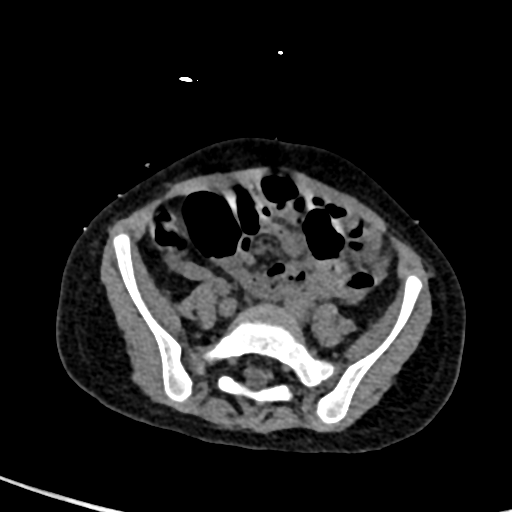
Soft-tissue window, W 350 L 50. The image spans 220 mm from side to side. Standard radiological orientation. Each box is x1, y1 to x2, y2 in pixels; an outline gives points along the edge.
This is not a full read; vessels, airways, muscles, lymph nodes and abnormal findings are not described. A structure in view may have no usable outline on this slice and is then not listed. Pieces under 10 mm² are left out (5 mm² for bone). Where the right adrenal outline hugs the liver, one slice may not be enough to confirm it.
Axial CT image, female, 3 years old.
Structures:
Large bowel at outline [157, 209, 168, 210, 176, 217, 175, 227, 189, 243, 186, 258, 207, 268, 213, 272, 213, 276, 202, 280, 191, 280, 178, 275, 168, 267, 156, 248, 150, 233, 149, 218]; outline [199, 190, 219, 192, 229, 202, 242, 232, 236, 245, 237, 253, 248, 272, 261, 273, 277, 261, 290, 263, 328, 280, 364, 271, 375, 279, 372, 288, 356, 304, 301, 298, 269, 302, 251, 296, 237, 280, 200, 255, 190, 239, 182, 219, 181, 204, 184, 196]; area 17.7 cm². Small bowel at outline [278, 173, 354, 212, 381, 233, 390, 258, 387, 273, 378, 283, 376, 275, 368, 269, 353, 270, 336, 278, 314, 274, 292, 261, 270, 231, 253, 239, 256, 261, 251, 265, 245, 264, 239, 251, 244, 233, 226, 191, 235, 182]; area 19.3 cm². Bone at outline [121, 234, 125, 235, 129, 240, 133, 277, 144, 306, 155, 322, 180, 347, 179, 361, 191, 381, 190, 393, 181, 401, 173, 399, 166, 392, 162, 358, 158, 343, 130, 295, 122, 277, 114, 246, 114, 239]; outline [247, 323, 281, 328, 296, 343, 301, 345, 315, 361, 329, 365, 332, 372, 318, 383, 307, 385, 294, 368, 265, 353, 249, 351, 227, 357, 211, 357, 208, 354, 240, 325]; outline [224, 376, 230, 378, 242, 388, 252, 393, 260, 392, 262, 390, 267, 390, 279, 386, 285, 386, 287, 388, 289, 397, 287, 399, 258, 400, 245, 393, 232, 393, 223, 390, 219, 386, 219, 380]; outline [410, 276, 415, 276, 420, 281, 421, 287, 405, 323, 389, 345, 361, 377, 351, 396, 345, 414, 335, 422, 325, 422, 317, 412, 320, 400, 336, 387, 351, 365, 374, 352, 387, 339, 400, 315, 406, 282]. Body surface (skin): outline [241, 137, 316, 146, 348, 159, 377, 181, 420, 224, 451, 265, 465, 305, 461, 366, 445, 404, 415, 434, 387, 447, 360, 453, 289, 453, 222, 445, 126, 417, 89, 395, 66, 371, 56, 344, 57, 304, 68, 256, 82, 231, 112, 200, 157, 170, 202, 147].